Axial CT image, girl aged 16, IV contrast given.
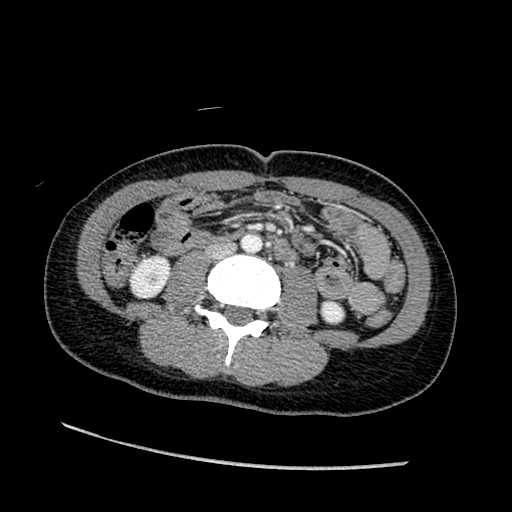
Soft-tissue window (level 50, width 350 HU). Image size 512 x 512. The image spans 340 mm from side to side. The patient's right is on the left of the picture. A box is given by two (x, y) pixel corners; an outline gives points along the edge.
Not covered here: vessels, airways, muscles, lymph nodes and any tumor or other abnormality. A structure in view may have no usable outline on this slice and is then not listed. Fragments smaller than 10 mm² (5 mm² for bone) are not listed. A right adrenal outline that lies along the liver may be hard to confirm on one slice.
Anatomy:
Large intestine at outline (181, 192) (202, 192) (214, 196) (216, 199) (186, 209) (156, 209) (153, 224) (137, 247) (135, 262) (128, 274) (127, 283) (118, 289) (107, 287) (102, 276) (102, 253) (120, 216) (141, 202) (151, 201) (159, 206) (168, 195); (365, 309)-(393, 327); (384, 258)-(405, 293); 19.7 cm². Right kidney: (130, 256)-(169, 298); 5.5 cm². Small intestine at outline (214, 201) (231, 201) (233, 204) (197, 214) (190, 218) (189, 225) (193, 229) (213, 235) (228, 234) (244, 225) (244, 229) (237, 237) (230, 241) (217, 241) (199, 248) (190, 247) (177, 255) (159, 253) (151, 248) (149, 238) (156, 224) (159, 210) (189, 211); (254, 191)-(300, 205); outline (269, 232) (274, 233) (284, 239) (295, 252) (297, 259) (294, 261) (278, 260) (276, 258) (276, 252) (273, 243) (267, 235); outline (294, 231) (302, 233) (316, 247) (316, 250) (313, 255) (309, 257) (301, 253) (294, 246) (291, 240) (291, 235); outline (332, 254) (339, 254) (345, 260) (345, 271) (353, 282) (369, 282) (381, 290) (384, 297) (382, 306) (371, 313) (362, 314) (352, 307) (345, 297) (327, 297) (318, 290) (315, 272) (324, 259); outline (324, 206) (331, 206) (351, 212) (376, 227) (386, 236) (389, 245) (389, 258) (381, 277) (377, 279) (372, 278) (364, 271) (362, 258) (358, 250) (340, 235) (322, 215) (321, 212); 37.4 cm². Left kidney: (321, 300)-(345, 324); 2.0 cm². Bones at outline (197, 305) (203, 310) (204, 309) (218, 313) (223, 316) (233, 326) (241, 327) (256, 320) (264, 321) (267, 323) (267, 325) (257, 337) (254, 337) (251, 334) (246, 334) (242, 336) (236, 342) (234, 350) (231, 354) (230, 361) (228, 364) (226, 364) (225, 359) (228, 354) (229, 345) (228, 337) (220, 327) (214, 329) (210, 326) (208, 318) (195, 309); outline (232, 256) (248, 256) (269, 265) (279, 281) (278, 301) (262, 310) (242, 305) (223, 304) (216, 299) (207, 289) (208, 277) (219, 262). The skin surface is at outline (200, 144) (235, 144) (264, 153) (306, 150) (340, 156) (379, 172) (412, 200) (445, 252) (457, 300) (455, 330) (447, 359) (438, 376) (424, 391) (403, 403) (368, 415) (274, 415) (210, 400) (159, 397) (93, 371) (61, 347) (46, 317) (44, 270) (50, 244) (66, 214) (103, 180) (122, 168) (161, 152).